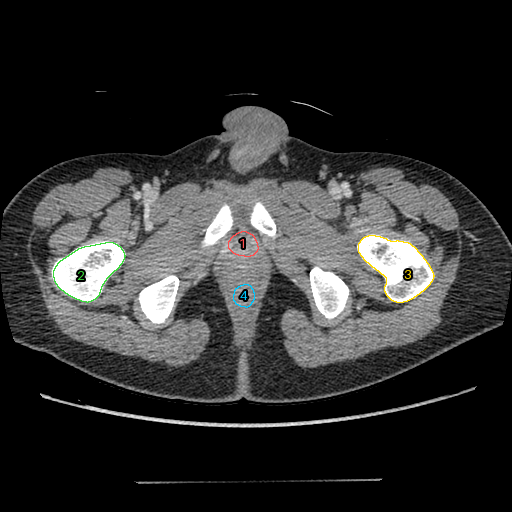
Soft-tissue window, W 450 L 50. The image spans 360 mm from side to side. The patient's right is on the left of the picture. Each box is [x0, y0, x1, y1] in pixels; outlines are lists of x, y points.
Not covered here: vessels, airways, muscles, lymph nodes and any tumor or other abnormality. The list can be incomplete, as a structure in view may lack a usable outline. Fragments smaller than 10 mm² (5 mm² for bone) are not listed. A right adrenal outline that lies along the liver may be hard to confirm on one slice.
CT, axial slice, male, 15 years old, with intravenous and oral contrast.
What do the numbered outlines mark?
1: prostate
2: right proximal femur
3: left proximal femur
4: rectum
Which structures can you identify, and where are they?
[{"structure": "rectum", "location": ["[233, 284, 254, 307]"]},
{"structure": "prostate", "location": ["[228, 231, 258, 256]"]},
{"structure": "right proximal femur", "location": ["outline 105,242 113,242 120,246 125,256 119,267 104,282 99,295 95,299 86,302 76,299 61,290 53,277 53,270 57,263 78,248"]},
{"structure": "left proximal femur", "location": ["outline 368,235 380,236 391,241 408,242 414,246 433,272 434,276 430,284 407,301 391,300 384,291 386,278 366,262 358,252 358,243"]},
{"structure": "other bones", "location": ["[138, 275, 179, 323]", "outline 225,205 229,207 232,220 231,227 215,242 207,244 205,241 205,231 222,207", "outline 258,202 264,207 276,226 275,235 273,236 270,236 262,232 256,228 250,221 252,212 254,210 253,209", "[309, 266, 349, 318]"]},
{"structure": "skin surface", "location": ["outline 245,105 259,106 275,113 296,137 324,150 406,156 447,172 467,187 510,237 510,295 499,324 456,349 384,383 332,399 292,405 262,405 247,401 199,405 155,399 103,383 45,353 22,345 12,332 1,295 1,216 13,197 44,170 72,158 110,152 167,154 214,134 229,112"]}]